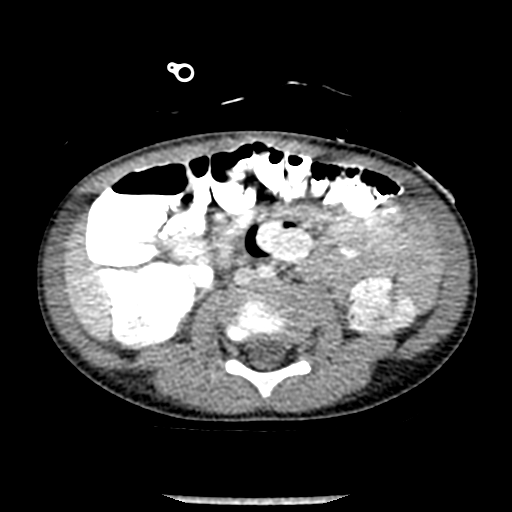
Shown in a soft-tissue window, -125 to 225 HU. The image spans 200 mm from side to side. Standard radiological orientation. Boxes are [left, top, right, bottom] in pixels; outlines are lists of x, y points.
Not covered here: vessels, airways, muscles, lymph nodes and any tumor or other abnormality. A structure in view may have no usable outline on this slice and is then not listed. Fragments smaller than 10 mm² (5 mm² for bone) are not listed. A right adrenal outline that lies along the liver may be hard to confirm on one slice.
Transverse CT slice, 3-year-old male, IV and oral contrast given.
Anatomy:
Liver at outline 82,213 85,214 83,235 85,254 97,272 107,302 109,336 105,342 91,337 80,325 72,311 64,282 66,242 70,230. The small intestine is at outline 250,138 260,138 319,158 371,166 400,180 428,215 441,245 443,277 432,310 426,315 418,315 416,303 399,281 384,273 374,273 362,275 352,283 341,313 332,293 323,283 301,281 292,275 291,268 309,258 317,245 310,229 292,215 261,215 248,220 240,230 239,239 242,255 251,262 227,273 218,274 208,262 171,259 164,252 158,234 191,185 188,159. Large intestine at outline 168,160 186,162 190,183 159,229 157,241 171,261 208,264 214,277 203,288 184,324 172,338 147,349 129,351 120,348 112,339 110,301 101,274 86,248 89,209 120,174; outline 264,217 290,217 301,222 313,238 314,247 312,251 304,259 294,263 248,257 243,251 242,232 248,223; outline 370,276 390,278 405,290 416,309 415,320 409,327 383,335 362,334 350,329 346,318 348,295 359,280. Skeleton at outline 229,360 235,360 250,370 259,373 267,373 281,370 302,360 308,363 310,370 304,374 296,374 283,378 270,390 269,395 263,396 258,387 250,380 238,374 232,374 226,370 225,364; [228, 302, 285, 340]. Outer skin contour at outline 208,132 285,132 344,140 411,162 447,188 473,242 477,293 465,335 432,375 394,399 344,417 289,423 204,423 167,417 129,403 91,381 70,363 44,323 37,294 38,251 53,211 66,193 94,169 157,142.